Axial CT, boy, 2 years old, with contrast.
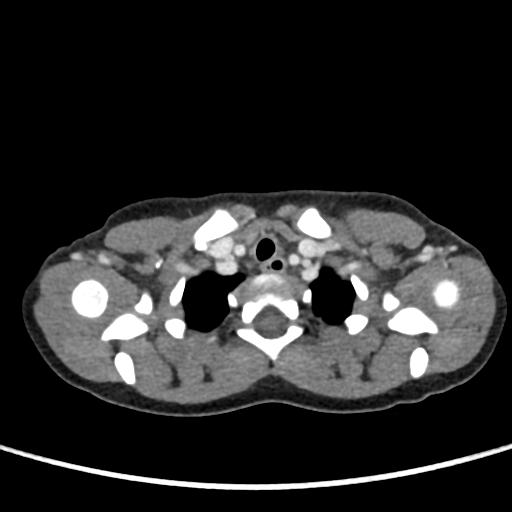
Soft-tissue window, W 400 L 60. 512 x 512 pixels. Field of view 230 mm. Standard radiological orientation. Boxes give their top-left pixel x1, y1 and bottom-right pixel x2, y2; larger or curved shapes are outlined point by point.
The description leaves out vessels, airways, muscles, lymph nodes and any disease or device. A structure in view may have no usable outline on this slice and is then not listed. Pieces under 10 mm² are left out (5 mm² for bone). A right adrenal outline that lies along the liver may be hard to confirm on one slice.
On this slice:
Right lung: outline [207, 273, 222, 277, 240, 275, 242, 279, 227, 293, 225, 297, 227, 310, 220, 321, 210, 329, 203, 330, 189, 324, 183, 298, 186, 285, 194, 278, 198, 278]
Spinal canal: outline [265, 310, 274, 310, 278, 312, 282, 319, 282, 329, 280, 333, 273, 338, 266, 338, 262, 336, 258, 329, 258, 318, 260, 314]
Esophagus: x1=261 y1=258 x2=287 y2=273
Left lung: outline [323, 270, 329, 271, 341, 282, 348, 282, 353, 289, 353, 299, 351, 301, 349, 312, 337, 322, 326, 320, 314, 309, 311, 285, 320, 276]
Skeleton: outline [86, 280, 94, 280, 98, 282, 107, 292, 105, 308, 99, 315, 95, 317, 88, 317, 82, 315, 76, 310, 72, 303, 73, 291, 81, 282]; outline [127, 313, 133, 314, 140, 319, 147, 326, 147, 329, 144, 332, 129, 339, 113, 338, 103, 340, 102, 334, 104, 331, 118, 317]; x1=114 y1=352 x2=135 y2=383; x1=135 y1=294 x2=151 y2=314; x1=165 y1=318 x2=184 y2=338; x1=170 y1=278 x2=184 y2=305; outline [217, 210, 223, 210, 227, 212, 234, 219, 237, 226, 228, 233, 209, 240, 206, 243, 207, 247, 204, 250, 197, 249, 195, 246, 194, 239, 195, 233]; outline [293, 325, 300, 328, 301, 333, 283, 346, 274, 359, 256, 345, 241, 337, 237, 332, 240, 329, 252, 329, 263, 338, 276, 339, 283, 336, 287, 332, 288, 328]; outline [266, 294, 272, 294, 283, 300, 293, 300, 297, 305, 297, 316, 294, 319, 291, 319, 277, 306, 272, 303, 267, 303, 256, 313, 251, 321, 247, 323, 243, 321, 242, 311, 244, 305, 250, 301, 255, 302, 261, 296]; x1=255 y1=275 x2=280 y2=283; outline [310, 208, 315, 209, 320, 217, 328, 225, 330, 229, 330, 234, 328, 236, 321, 238, 314, 237, 303, 232, 298, 227, 298, 220, 302, 214]; x1=345 y1=314 x2=367 y2=334; x1=351 y1=275 x2=368 y2=300; x1=383 y1=294 x2=399 y2=311; outline [409, 307, 416, 308, 424, 314, 434, 323, 437, 331, 435, 333, 423, 331, 415, 334, 407, 334, 392, 329, 388, 325, 388, 322, 400, 310]; x1=410 y1=347 x2=428 y2=377; outline [446, 280, 452, 282, 457, 288, 457, 298, 450, 306, 439, 305, 434, 296, 434, 291, 438, 284]
Outer skin contour: outline [285, 189, 363, 190, 390, 194, 409, 202, 470, 243, 485, 259, 510, 303, 510, 314, 497, 344, 478, 372, 443, 393, 380, 411, 336, 414, 283, 404, 262, 404, 219, 415, 176, 417, 128, 409, 82, 391, 61, 378, 35, 347, 22, 313, 23, 296, 30, 280, 54, 251, 92, 231, 119, 209, 155, 197]